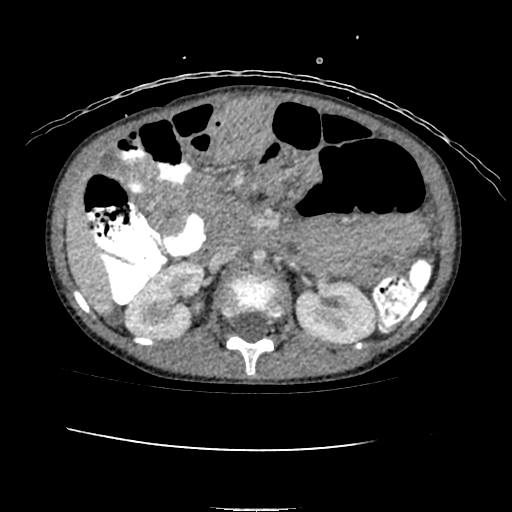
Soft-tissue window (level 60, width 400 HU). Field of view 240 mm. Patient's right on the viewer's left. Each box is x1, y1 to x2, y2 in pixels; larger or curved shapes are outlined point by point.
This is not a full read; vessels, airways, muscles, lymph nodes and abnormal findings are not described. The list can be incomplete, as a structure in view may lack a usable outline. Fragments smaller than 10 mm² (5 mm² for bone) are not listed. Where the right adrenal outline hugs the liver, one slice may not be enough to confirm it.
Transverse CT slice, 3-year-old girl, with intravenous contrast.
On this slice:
The spinal canal is at outline [247, 311, 257, 311, 262, 313, 268, 322, 268, 329, 266, 334, 255, 341, 247, 341, 241, 338, 235, 329, 235, 324, 238, 317]. The liver is at outline [89, 168, 92, 170, 83, 184, 80, 203, 85, 223, 98, 249, 109, 281, 112, 307, 107, 317, 104, 317, 91, 305, 80, 289, 72, 273, 67, 250, 66, 225, 70, 199, 81, 175]. Gallbladder at outline [108, 147, 114, 148, 119, 155, 119, 166, 115, 171, 110, 173, 100, 171, 97, 167, 97, 161, 101, 152]. Duodenum: x1=190 y1=240 x2=232 y2=265. The small intestine is at outline [253, 95, 275, 96, 331, 110, 375, 131, 370, 136, 318, 145, 315, 149, 318, 176, 304, 187, 292, 202, 291, 209, 303, 220, 340, 216, 417, 216, 427, 228, 428, 240, 422, 253, 406, 269, 388, 273, 371, 285, 363, 286, 346, 277, 306, 271, 291, 259, 255, 241, 220, 237, 182, 257, 172, 257, 168, 253, 138, 198, 117, 175, 121, 165, 117, 140, 148, 122, 199, 104]. Large intestine: outline [94, 173, 118, 179, 135, 197, 139, 209, 158, 234, 167, 257, 165, 263, 124, 304, 114, 298, 106, 264, 82, 204, 84, 187]; outline [374, 137, 394, 140, 411, 152, 426, 185, 423, 205, 410, 213, 299, 216, 293, 205, 320, 177, 318, 149, 326, 144, 340, 145]; outline [421, 258, 430, 263, 431, 272, 420, 296, 394, 329, 383, 332, 379, 328, 378, 313, 372, 298, 374, 286, 378, 281, 390, 274, 404, 273, 413, 261]. The right kidney is at outline [183, 262, 199, 265, 203, 276, 197, 291, 187, 297, 179, 296, 177, 302, 188, 307, 201, 301, 204, 305, 203, 311, 194, 315, 188, 329, 175, 337, 160, 339, 131, 332, 124, 323, 124, 313, 128, 305, 156, 275]. The left kidney is at outline [318, 275, 327, 276, 331, 282, 347, 281, 368, 298, 376, 316, 375, 327, 369, 335, 357, 341, 339, 343, 320, 339, 303, 329, 296, 316, 296, 300, 308, 289, 318, 293, 315, 281]. Skeleton at x1=76 y1=293 x2=87 y2=309; x1=136 y1=338 x2=150 y2=344; outline [233, 337, 238, 337, 251, 344, 263, 339, 267, 339, 272, 342, 273, 347, 269, 351, 262, 352, 257, 357, 254, 365, 254, 370, 252, 373, 249, 373, 246, 369, 246, 363, 242, 354, 238, 350, 230, 349, 227, 346, 227, 342]; outline [250, 278, 254, 279, 259, 283, 268, 283, 273, 290, 273, 292, 262, 308, 254, 306, 245, 306, 240, 304, 238, 301, 237, 295, 233, 287, 234, 284, 238, 281, 245, 281]; x1=412 y1=302 x2=424 y2=318. The outer skin contour is at outline [234, 81, 280, 83, 320, 90, 350, 100, 408, 127, 437, 152, 447, 168, 455, 189, 461, 224, 459, 263, 451, 290, 436, 317, 417, 339, 364, 374, 326, 383, 287, 386, 214, 385, 163, 379, 134, 367, 96, 343, 74, 321, 56, 291, 46, 256, 46, 217, 56, 179, 75, 148, 92, 133, 120, 118].